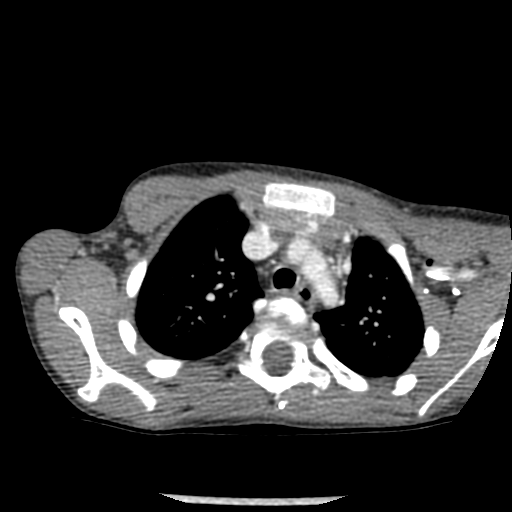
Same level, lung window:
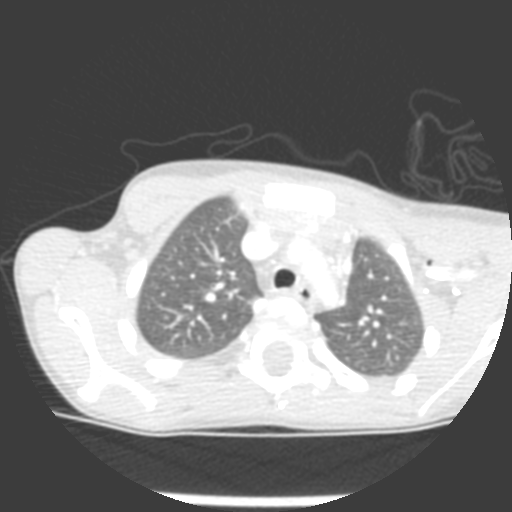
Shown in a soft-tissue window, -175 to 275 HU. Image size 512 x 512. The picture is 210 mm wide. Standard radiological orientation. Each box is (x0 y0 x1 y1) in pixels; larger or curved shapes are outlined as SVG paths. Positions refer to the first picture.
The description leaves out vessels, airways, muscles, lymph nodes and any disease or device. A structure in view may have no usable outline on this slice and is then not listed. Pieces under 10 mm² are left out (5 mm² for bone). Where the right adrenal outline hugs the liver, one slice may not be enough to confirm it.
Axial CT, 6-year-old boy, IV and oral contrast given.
Structures:
Spinal canal: (261 342 294 372). The right lung is at outline M219 195L229 196L247 221L241 250L253 266L262 294L253 302L251 320L224 348L198 358L166 355L152 347L138 329L135 317L138 295L152 260L172 230L195 206Z. Left lung: outline M362 239L376 244L398 268L421 320L419 348L406 366L393 374L362 373L340 360L329 347L317 319L322 312L335 310L346 303L354 249Z. Thymus at outline M272 209L329 218L345 224L347 229L340 242L335 246L307 233L271 227L264 221L263 214L267 210Z. Esophagus at (293 283 316 306). The bones are at outline M62 307H76L85 314L101 359L106 365L139 384L151 394L156 401L152 409H147L137 395L120 383L111 382L105 384L99 390L97 398L93 401L84 399L78 393V389L83 387L90 377V360L79 336L59 316L58 312Z; (118 320 136 354); (126 260 146 297); (146 359 180 378); outline M265 324H274V328L281 331L280 335L288 336L289 339H274L264 347L260 355L262 369L272 377L286 375L292 369V363L295 360L294 347L290 342L298 341L305 345L308 360L329 375V382L325 388L318 387L309 381H301L280 392L276 397L277 395L274 392L267 390L240 371L239 364L251 359L250 350L254 336Z; (241 332 247 339); (263 183 334 216); (270 298 306 324); (278 401 286 409); outline M318 338L322 341L326 349L339 362L360 376L365 381L367 384L366 389L363 391H354L337 381L330 369L314 353L313 345L315 340Z; (389 246 411 280); (392 374 416 395); outline M501 319L502 321L498 329V335L496 337L494 347L492 350L472 363L452 384L441 392L427 407L423 414L420 415L419 410L421 407L434 394L443 388L468 363L475 353L488 328L492 324Z; (424 326 439 356). Skin surface at outline M206 160L306 168L355 180L402 198L480 209L509 220L510 307L491 355L461 406L427 425L397 431L254 426L145 434L109 425L70 402L42 366L26 329L16 284V263L22 248L31 238L47 230L83 231L101 226L113 215L133 181L149 170L178 162Z.